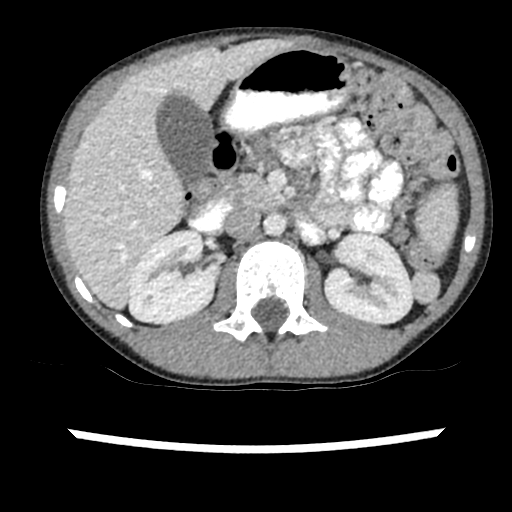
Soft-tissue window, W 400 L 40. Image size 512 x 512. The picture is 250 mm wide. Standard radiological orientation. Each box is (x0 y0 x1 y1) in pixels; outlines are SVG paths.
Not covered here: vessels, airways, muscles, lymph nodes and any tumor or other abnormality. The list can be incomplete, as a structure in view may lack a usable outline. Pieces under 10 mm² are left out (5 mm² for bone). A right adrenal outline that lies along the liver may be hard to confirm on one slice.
CT, axial slice, male, 8 years old, IV contrast given.
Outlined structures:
- Liver: outline M266 39L291 40L294 43L272 53L240 77L228 80L208 109L180 89H170L161 96L155 110L154 132L165 160L181 183L182 214L136 262L127 279L125 304L119 309L109 307L88 287L76 269L64 240V215L72 165L86 127L117 87L134 74L204 48L215 46L222 53L238 44Z; 52.9 cm²
- Right kidney: outline M180 231L198 233L202 249L196 258L180 261L177 264L178 271L186 275L203 270L213 261L218 263L220 271L213 295L202 310L188 317L167 323L140 321L129 310L128 292L132 274L141 258L157 241Z; 14.2 cm²
- Gallbladder: outline M174 91L191 97L205 111L211 123L212 147L209 163L204 173L193 183H186L177 174L158 138V108L164 96Z; 9.2 cm²
- Large intestine: outline M218 128L228 130L236 137L239 163L231 175L223 178L219 182L213 194L195 207L187 217L184 218L185 190L199 181L208 171L214 149V132Z; outline M363 67L383 70L402 79L414 97L439 118L455 145L458 175L442 181L431 180L384 153L364 120L345 112L352 96L355 73Z; (406 236 447 270); 24.0 cm²
- Duodenum: outline M226 179L232 181L238 188L240 193L239 203L226 217L223 223V228L218 234L209 235L194 230L189 224L190 216L197 208L208 202L215 195L220 184Z; outline M288 201L299 205L324 228L326 232V238L321 244L307 245L301 240L291 217L290 211L285 205Z; 6.2 cm²
- Stomach: outline M298 47L331 53L347 64L352 85L345 107L333 115L284 125L252 139H244L223 126L221 112L236 84L274 54Z; 19.7 cm²
- Pancreas: (237 172 281 213); 2.9 cm²
- Small intestine: outline M345 114L359 118L379 151L401 165L404 186L394 203L395 221L387 235L338 225L326 227L298 202L288 175L279 167L268 168L250 147L252 141L262 136L311 130L335 122Z; 26.7 cm²
- Spinal canal: (251 298 286 331)
- Left kidney: outline M351 232L382 238L401 259L412 292V304L398 321L376 324L357 319L339 311L326 299L324 280L338 266L344 268L362 287L369 286L373 281L368 273L341 263L334 255L339 239Z; 14.1 cm²
- Spleen: (411 272 439 303); (415 181 458 252); 7.5 cm²
- Bones: (54 187 65 210); (76 279 91 300); (117 315 129 325); outline M264 242L284 244L298 254L304 269L303 308L324 330L281 332L280 328L289 315V308L276 294L273 285L269 286V293L260 298L250 311L260 328L258 331L251 332L241 340L215 328L236 307V278L243 256L250 248Z; (465 237 474 250)
- Skin surface: outline M247 26L330 32L394 54L422 69L450 91L468 115L481 142L492 200L491 241L483 271L464 303L434 335L397 365L367 379L316 385L260 383L206 386L158 377L120 355L89 329L69 306L48 268L40 226L42 179L56 130L81 89L110 65L158 42L199 31Z